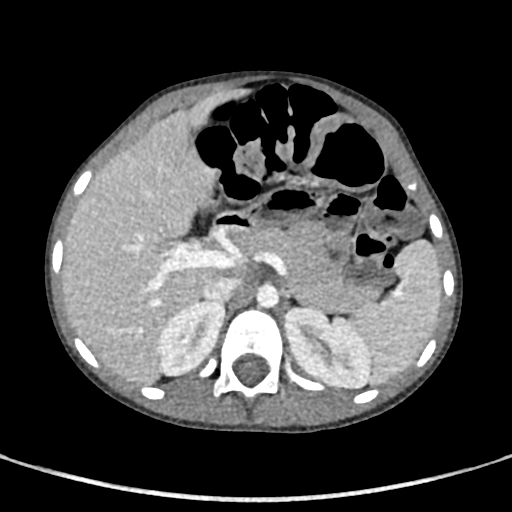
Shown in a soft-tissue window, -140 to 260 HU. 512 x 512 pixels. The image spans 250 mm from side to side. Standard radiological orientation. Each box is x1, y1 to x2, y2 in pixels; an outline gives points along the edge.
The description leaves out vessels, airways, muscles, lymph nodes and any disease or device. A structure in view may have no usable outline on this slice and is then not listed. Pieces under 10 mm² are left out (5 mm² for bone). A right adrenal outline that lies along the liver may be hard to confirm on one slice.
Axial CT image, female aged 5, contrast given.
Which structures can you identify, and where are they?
| Structure | Location |
|---|---|
| Spinal canal | x1=234 y1=354 x2=266 y2=384 |
| Liver | outline [238, 88, 249, 91, 212, 106, 203, 123, 191, 131, 195, 155, 212, 172, 209, 203, 196, 210, 183, 236, 165, 241, 161, 262, 147, 286, 153, 292, 167, 275, 185, 269, 211, 267, 220, 272, 205, 284, 199, 299, 172, 315, 161, 329, 156, 348, 157, 379, 147, 383, 127, 379, 91, 352, 70, 317, 64, 289, 64, 250, 71, 218, 97, 173, 141, 140, 160, 120, 191, 107, 207, 96] |
| Spleen | outline [420, 239, 432, 245, 440, 273, 439, 311, 434, 329, 410, 364, 388, 380, 371, 385, 373, 364, 370, 351, 350, 316, 365, 304, 379, 303, 404, 290, 404, 283, 396, 272, 396, 259, 405, 247] |
| Stomach | x1=246 y1=187 x2=324 y2=225 |
| Pancreas | outline [271, 226, 278, 228, 283, 233, 291, 246, 293, 251, 293, 263, 290, 268, 287, 266, 281, 257, 272, 250, 250, 252, 246, 251, 241, 245, 240, 240, 244, 235]; x1=291 y1=284 x2=379 y2=312 |
| Duodenum | x1=213 y1=210 x2=254 y2=229 |
| Small intestine | outline [340, 191, 358, 197, 375, 212, 402, 212, 412, 205, 423, 216, 425, 230, 421, 235, 405, 240, 360, 215, 353, 226, 350, 256, 343, 265, 341, 280, 316, 284, 293, 283, 291, 271, 295, 251, 286, 234, 287, 228, 314, 219, 327, 200] |
| Large intestine | outline [271, 82, 311, 84, 329, 93, 343, 110, 351, 113, 376, 138, 385, 157, 386, 170, 407, 190, 406, 207, 398, 211, 375, 210, 369, 202, 375, 193, 373, 187, 355, 191, 322, 185, 301, 171, 290, 170, 269, 180, 259, 195, 249, 201, 225, 199, 213, 208, 211, 188, 214, 172, 198, 157, 193, 144, 194, 135, 213, 108, 228, 100, 241, 100]; outline [361, 217, 394, 235, 397, 239, 397, 243, 389, 249, 393, 255, 396, 278, 391, 285, 374, 287, 355, 285, 343, 281, 344, 267, 352, 261, 354, 232] |
| Right kidney | outline [208, 301, 221, 304, 225, 313, 214, 346, 193, 368, 177, 375, 163, 373, 159, 368, 158, 345, 164, 327, 174, 315, 184, 308] |
| Left kidney | outline [292, 307, 319, 312, 329, 322, 337, 316, 342, 317, 351, 324, 363, 341, 370, 359, 369, 377, 362, 387, 332, 385, 312, 376, 299, 366, 284, 323, 285, 315] |
| Bones | x1=52 y1=241 x2=62 y2=272; x1=74 y1=171 x2=91 y2=194; x1=75 y1=338 x2=97 y2=367; x1=142 y1=387 x2=164 y2=399; x1=200 y1=358 x2=216 y2=376; outline [250, 310, 257, 310, 268, 315, 278, 329, 282, 351, 279, 359, 277, 389, 274, 393, 258, 392, 252, 396, 247, 396, 239, 390, 229, 390, 216, 396, 214, 386, 221, 375, 221, 354, 226, 334, 233, 320, 238, 315] with a hole [252, 351, 263, 356, 268, 361, 271, 370, 256, 386, 247, 388, 234, 375, 231, 364, 242, 353]; outline [287, 363, 293, 373, 307, 380, 317, 382, 323, 388, 319, 390, 310, 390, 302, 387, 295, 381, 293, 381, 287, 371]; x1=354 y1=390 x2=377 y2=403; x1=417 y1=340 x2=435 y2=366; x1=429 y1=215 x2=442 y2=237; x1=443 y1=271 x2=453 y2=295 |
| Skin surface | outline [240, 71, 289, 74, 330, 82, 351, 89, 381, 106, 405, 133, 451, 224, 462, 276, 461, 309, 451, 343, 434, 371, 413, 393, 369, 419, 310, 433, 218, 431, 167, 423, 124, 405, 96, 386, 74, 363, 52, 321, 44, 278, 46, 241, 60, 196, 80, 164, 141, 103, 160, 90, 195, 78] |